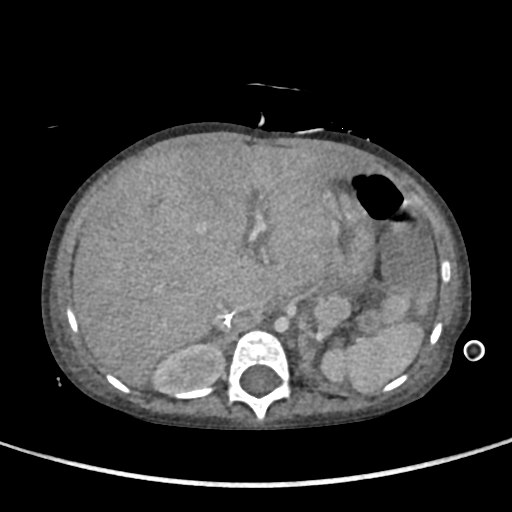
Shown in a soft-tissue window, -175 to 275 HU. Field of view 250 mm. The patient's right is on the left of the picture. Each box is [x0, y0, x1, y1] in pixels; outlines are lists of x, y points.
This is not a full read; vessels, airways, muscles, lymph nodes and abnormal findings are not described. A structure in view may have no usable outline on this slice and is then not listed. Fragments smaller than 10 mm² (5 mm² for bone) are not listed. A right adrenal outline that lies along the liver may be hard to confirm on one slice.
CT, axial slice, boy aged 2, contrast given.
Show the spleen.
Outline 406,323 415,323 422,328 421,344 410,364 381,387 362,392 354,389 346,379 335,383 324,374 320,361 328,349 356,344.
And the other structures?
Liver: outline 216,143 333,152 356,158 365,168 332,179 322,186 328,272 320,285 245,314 230,308 218,311 213,315 212,327 205,337 166,353 140,384 134,383 103,365 84,341 73,294 74,263 80,239 98,202 128,172 179,149
Right kidney: outline 198,345 212,345 223,356 223,368 213,382 205,387 175,393 161,391 153,385 152,374 160,361 177,350
Right adrenal gland: [215, 338, 222, 345]
Spinal canal: [241, 366, 277, 395]
Left adrenal gland: [299, 316, 314, 355]
Pancreas: [314, 296, 350, 335]
Stomach: outline 326,188 334,188 350,198 374,240 374,266 371,276 351,296 337,295 329,287 330,243 323,199
Large intestine: [330, 336, 345, 346]; outline 357,172 382,172 388,175 414,204 425,223 435,255 436,273 417,295 395,290 383,273 380,239 345,186 347,179; [356, 309, 381, 333]
Small intestine: outline 436,278 437,289 435,300 429,314 409,317 388,323 385,323 383,321 383,313 380,305 389,293 395,292 414,298 421,295 434,282
Bones: [68, 310, 77, 331]; [107, 375, 128, 392]; [176, 388, 210, 398]; outline 255,331 269,334 279,343 285,357 288,375 286,381 288,394 272,400 261,418 258,417 247,402 241,399 230,400 229,395 231,386 229,378 234,353 240,340 with a hole 257,362 269,365 284,380 280,387 261,398 249,395 238,383 241,373 249,365; [384, 376, 405, 390]; [430, 324, 441, 343]; [442, 262, 449, 280]
Skin surface: outline 194,122 227,122 266,132 308,132 318,128 353,134 400,158 435,189 453,215 463,239 469,265 471,306 448,369 424,395 390,413 352,423 297,429 200,429 153,423 115,411 83,393 62,372 44,332 42,273 48,245 64,207 93,173 125,148 161,130